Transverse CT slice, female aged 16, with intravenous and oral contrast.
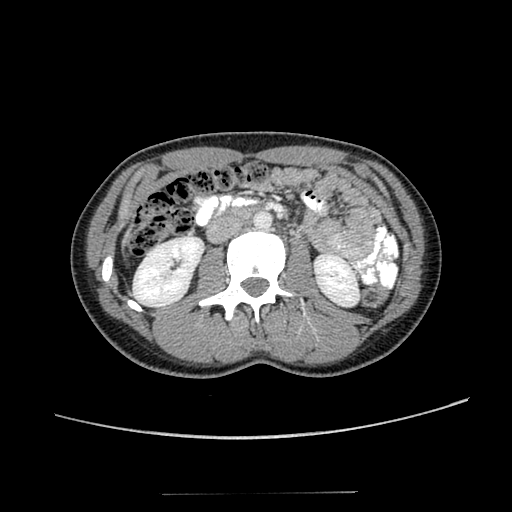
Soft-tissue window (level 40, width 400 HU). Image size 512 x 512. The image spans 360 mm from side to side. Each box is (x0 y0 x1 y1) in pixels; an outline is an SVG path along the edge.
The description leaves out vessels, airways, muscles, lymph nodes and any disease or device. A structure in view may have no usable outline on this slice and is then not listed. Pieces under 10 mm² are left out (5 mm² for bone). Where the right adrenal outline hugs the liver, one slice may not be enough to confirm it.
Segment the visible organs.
Liver: outline M134 219L133 228L127 238L122 254V240Z
Large intestine: outline M251 160L262 161L267 166L268 172L263 181L193 195L189 203L193 227L189 234L168 237L138 257L130 252L127 243L136 225V211L148 194L164 183L190 172Z; outline M370 284H378L388 291L384 300L376 307H367L361 301L363 290Z; 28.3 cm²
Right kidney: outline M183 236H195L204 243L203 253L193 270L187 291L178 300L160 306L144 305L137 301L132 293V282L141 261L163 242Z; 17.6 cm²
Small intestine: outline M290 166L312 167L321 173L334 172L359 189L377 208L387 228L394 234L399 251L397 277L391 289L375 281L364 283L347 258L333 251H322L312 244L300 228L306 209L298 185L277 184L267 191H242L245 196L263 201L229 206L205 225L197 223L192 208V200L196 196L232 193L259 185L267 179L272 168Z; 46.0 cm²
Spinal canal: outline M250 277H261L267 281L268 286L260 295L253 296L243 288V281Z
Left kidney: outline M321 253H331L339 256L352 269L360 293V299L354 306L342 307L334 303L319 288L314 274L313 263L316 256Z; 9.2 cm²
Bones: (102 257 112 280); (128 300 141 311); outline M249 231L273 234L283 244L284 266L277 275V284L290 294L277 293L273 303L261 304L258 319L255 318L252 306L248 302L241 301L234 307L232 317L227 319L226 310L221 304L202 306L199 302L228 287L231 277L227 267L228 247L232 240Z with a hole M250 276L263 277L269 282V287L258 297L247 294L239 284Z
Skin surface: outline M214 132H293L349 142L378 153L405 175L424 199L437 226L441 269L427 310L400 345L364 367L328 377L298 375L257 364L218 377L195 378L167 375L143 367L123 355L102 335L78 297L70 266L72 237L82 211L107 176L132 154L168 140Z